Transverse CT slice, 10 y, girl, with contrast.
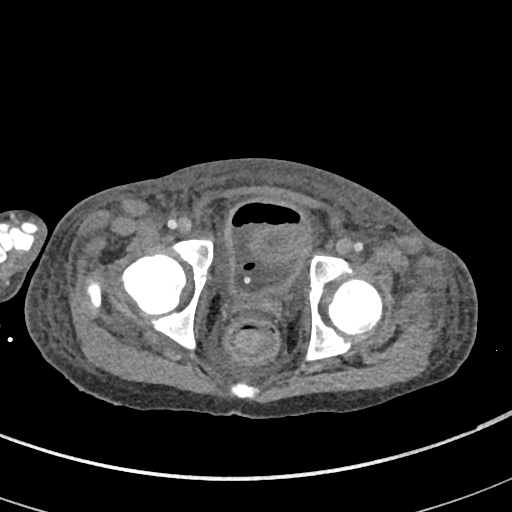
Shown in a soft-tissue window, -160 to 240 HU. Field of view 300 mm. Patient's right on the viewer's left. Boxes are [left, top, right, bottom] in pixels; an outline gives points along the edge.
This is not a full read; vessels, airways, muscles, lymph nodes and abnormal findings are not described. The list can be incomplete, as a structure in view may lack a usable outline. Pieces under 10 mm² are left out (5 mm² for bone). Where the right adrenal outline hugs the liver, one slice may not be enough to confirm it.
Outlined structures:
The right femoral head is at [88, 279, 101, 307]; outline 150,254 164,254 172,257 180,264 186,276 186,283 178,305 167,313 151,314 141,310 120,281 120,276 128,265. Rectum at outline 246,312 265,314 279,329 281,345 276,358 269,364 242,367 232,362 224,350 222,345 223,332 234,319. The urinary bladder is at outline 255,198 274,198 300,209 309,221 312,241 303,269 283,295 255,307 243,308 232,301 228,292 225,228 231,208 with a hole 269,234 279,235 280,242 270,246 267,242. Uterus and cervix: [258, 299, 281, 316]. The left femoral head is at [328, 279, 382, 335]. Other bones: outline 1,224 5,225 8,230 14,228 18,229 24,224 31,224 35,227 32,234 32,241 30,246 27,249 18,249 15,247 9,248 5,252 4,259 1,261; outline 187,240 208,240 212,245 211,262 205,273 205,281 197,298 193,315 194,345 192,347 182,345 157,329 154,325 154,322 164,314 170,312 179,313 184,310 194,296 196,288 194,269 174,248 179,242; [233, 384, 252, 396]; outline 316,256 339,258 349,268 349,271 342,272 323,284 317,303 317,312 321,321 348,344 348,348 342,353 318,359 310,359 308,357 308,348 312,333 310,267 312,260. The outer skin contour is at outline 233,158 288,160 347,178 390,202 429,237 452,251 466,266 477,298 475,339 460,366 434,385 368,409 252,419 115,405 82,392 48,363 28,332 21,301 18,298 1,301 0,298 1,212 26,210 48,223 54,223 79,202 102,190 155,178 195,164.